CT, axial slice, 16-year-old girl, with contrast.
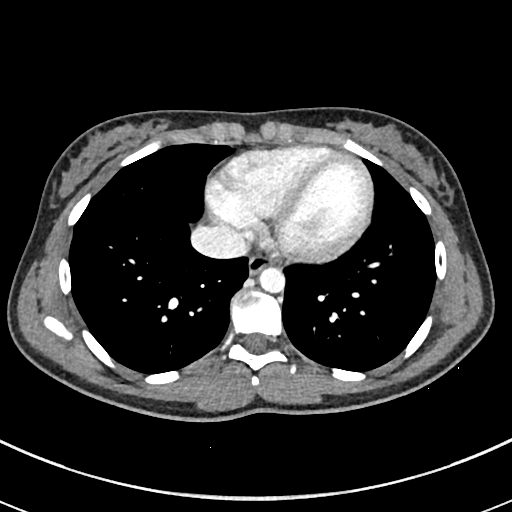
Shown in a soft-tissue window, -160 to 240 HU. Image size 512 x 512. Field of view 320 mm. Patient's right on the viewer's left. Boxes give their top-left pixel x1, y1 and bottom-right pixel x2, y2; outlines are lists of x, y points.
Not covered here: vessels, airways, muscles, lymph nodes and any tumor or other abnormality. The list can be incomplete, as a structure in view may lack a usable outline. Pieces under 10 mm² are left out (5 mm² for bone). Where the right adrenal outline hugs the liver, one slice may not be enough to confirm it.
Anatomy:
| Structure | Location |
|---|---|
| Vertebral canal | x1=244 y1=333 x2=267 y2=354 |
| Right lung | outline [184, 144, 227, 146, 231, 150, 203, 178, 199, 216, 187, 222, 189, 243, 202, 256, 215, 260, 245, 258, 247, 276, 229, 298, 227, 328, 214, 347, 176, 369, 147, 373, 115, 359, 93, 335, 72, 294, 70, 246, 76, 223, 90, 201, 114, 176, 126, 166, 163, 148] with a hole [174, 295, 182, 296, 180, 303, 174, 310, 167, 310, 167, 301] with a hole [200, 305, 204, 308, 199, 313, 191, 317, 187, 314] with a hole [164, 313, 168, 320, 163, 324, 159, 319] |
| Left lung | outline [367, 161, 382, 168, 425, 217, 433, 239, 435, 282, 425, 316, 407, 344, 386, 362, 371, 369, 353, 371, 320, 363, 291, 341, 282, 320, 286, 289, 284, 271, 295, 265, 328, 264, 348, 252, 363, 237, 373, 222, 376, 206, 376, 189] with a hole [372, 261, 381, 263, 377, 268, 367, 268, 366, 265] with a hole [320, 293, 327, 294, 322, 302, 317, 300] with a hole [333, 311, 339, 319, 330, 323, 327, 318] |
| Heart | outline [290, 144, 323, 145, 347, 152, 364, 164, 371, 178, 373, 204, 366, 228, 347, 250, 329, 261, 281, 259, 248, 236, 214, 225, 208, 217, 204, 188, 209, 173, 218, 163, 241, 151] |
| Esophagus | x1=249 y1=255 x2=272 y2=275 |
| Right breast | outline [152, 117, 168, 117, 172, 121, 157, 135, 99, 164, 61, 205, 55, 208, 48, 205, 50, 189, 56, 175, 91, 133, 108, 124] |
| Left breast | outline [325, 120, 385, 124, 401, 128, 411, 138, 425, 146, 448, 174, 457, 192, 455, 207, 451, 209, 445, 206, 417, 177, 396, 160, 333, 129, 325, 123] |
| Bone | outline [49, 316, 60, 322, 65, 329, 71, 334, 71, 337, 69, 339, 57, 334, 46, 326, 44, 320]; x1=59 y1=260 x2=70 y2=293; outline [88, 194, 89, 200, 85, 208, 77, 220, 74, 223, 70, 224, 68, 222, 68, 218, 71, 211, 74, 206, 84, 196]; outline [84, 331, 88, 332, 103, 348, 113, 366, 110, 366, 103, 362, 88, 347, 83, 337]; outline [152, 143, 157, 143, 158, 145, 158, 147, 154, 151, 130, 163, 124, 165, 122, 164, 122, 161, 125, 158]; x1=146 y1=371 x2=178 y2=384; outline [236, 344, 241, 346, 248, 353, 254, 355, 261, 355, 271, 351, 277, 351, 285, 357, 285, 360, 271, 361, 264, 364, 258, 369, 254, 369, 246, 362, 229, 356, 230, 349]; x1=232 y1=292 x2=281 y2=335; x1=333 y1=368 x2=364 y2=381; outline [348, 140, 352, 141, 369, 152, 376, 157, 381, 163, 375, 163, 347, 149, 344, 145]; outline [429, 317, 431, 318, 431, 324, 425, 338, 418, 347, 407, 356, 406, 348, 408, 344, 422, 324]; outline [411, 188, 417, 190, 425, 198, 430, 207, 429, 213, 425, 213, 415, 202, 410, 192]; x1=435 y1=242 x2=446 y2=278 |
| Body surface (skin) | outline [320, 106, 360, 108, 396, 118, 425, 136, 455, 172, 489, 269, 494, 312, 485, 334, 453, 367, 411, 393, 348, 411, 305, 415, 256, 413, 222, 421, 180, 421, 130, 411, 85, 395, 42, 371, 20, 351, 7, 321, 10, 287, 32, 231, 46, 180, 58, 158, 79, 136, 106, 120, 152, 110, 264, 112] |